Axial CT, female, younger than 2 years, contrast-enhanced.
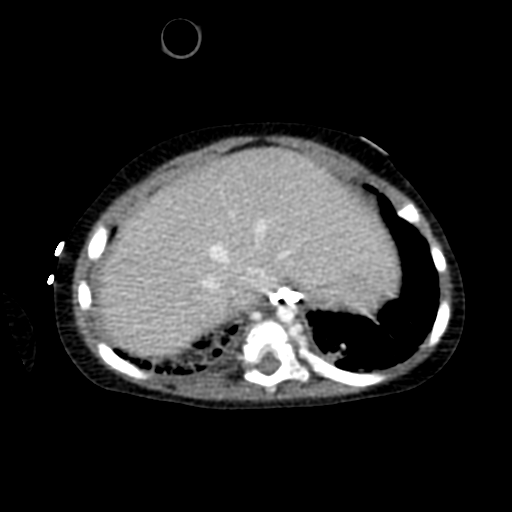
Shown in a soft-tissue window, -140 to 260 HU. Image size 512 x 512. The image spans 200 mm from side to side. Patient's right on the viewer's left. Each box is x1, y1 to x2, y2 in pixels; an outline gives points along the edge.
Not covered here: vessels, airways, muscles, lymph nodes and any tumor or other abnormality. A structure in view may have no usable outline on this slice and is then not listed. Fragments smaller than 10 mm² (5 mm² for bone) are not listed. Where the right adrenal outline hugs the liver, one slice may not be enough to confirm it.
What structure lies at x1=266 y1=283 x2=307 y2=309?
Esophagus.
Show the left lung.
Outline [382, 200, 426, 242, 437, 274, 437, 308, 429, 330, 402, 361, 386, 367, 347, 369, 339, 364, 350, 357, 346, 342, 342, 340, 321, 347, 315, 339, 317, 328, 311, 317, 320, 314, 348, 316, 384, 329, 381, 312, 402, 296, 404, 259, 382, 212].
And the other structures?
Spinal canal: x1=256 y1=351 x2=280 y2=374
Liver: outline [258, 146, 284, 147, 309, 158, 370, 205, 387, 230, 397, 255, 400, 267, 398, 293, 372, 310, 362, 312, 311, 305, 303, 285, 281, 281, 249, 307, 166, 355, 144, 358, 129, 353, 114, 341, 106, 328, 98, 305, 96, 283, 102, 263, 119, 241, 133, 213, 148, 197, 184, 172, 214, 158]
Bones: x1=78 y1=284 x2=90 y2=307; x1=88 y1=229 x2=105 y2=257; x1=100 y1=345 x2=141 y2=376; outline [264, 322, 274, 322, 284, 331, 295, 360, 306, 372, 305, 378, 291, 377, 283, 379, 273, 389, 269, 389, 264, 385, 250, 381, 246, 377, 252, 371, 257, 371, 268, 376, 274, 373, 280, 366, 280, 360, 271, 349, 264, 350, 254, 361, 249, 361, 244, 356, 244, 348, 251, 330]; outline [302, 348, 304, 348, 311, 354, 340, 370, 355, 374, 370, 374, 376, 376, 378, 379, 375, 382, 366, 385, 351, 385, 328, 377, 314, 368, 310, 361, 301, 352]; x1=400 y1=205 x2=417 y2=220; x1=431 y1=305 x2=448 y2=341; x1=432 y1=249 x2=445 y2=269
Skin surface: x1=16 y1=318 x2=31 y2=343; outline [257, 121, 313, 124, 369, 140, 389, 156, 432, 212, 459, 271, 464, 318, 450, 357, 422, 383, 388, 395, 323, 406, 209, 409, 107, 389, 86, 377, 66, 353, 53, 321, 53, 269, 62, 241, 103, 187, 131, 159, 162, 140, 198, 128]